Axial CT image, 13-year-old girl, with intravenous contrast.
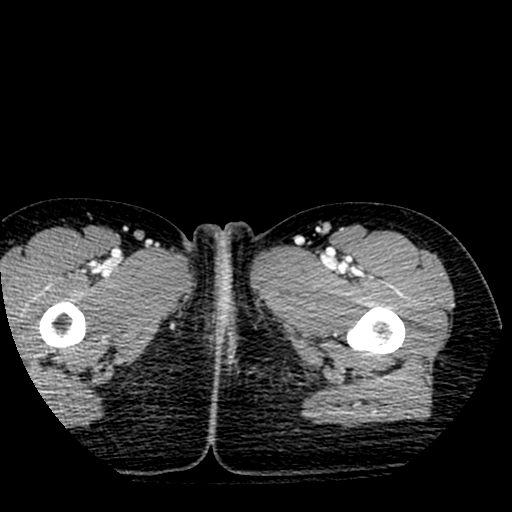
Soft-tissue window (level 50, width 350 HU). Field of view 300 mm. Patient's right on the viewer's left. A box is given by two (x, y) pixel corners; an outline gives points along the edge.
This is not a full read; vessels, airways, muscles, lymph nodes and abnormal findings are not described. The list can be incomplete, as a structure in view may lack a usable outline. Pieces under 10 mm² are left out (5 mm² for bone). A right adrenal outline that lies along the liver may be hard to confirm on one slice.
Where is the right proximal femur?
Outline (61, 302) (70, 302) (82, 313) (85, 321) (85, 332) (83, 338) (79, 342) (64, 347) (55, 347) (49, 345) (42, 338) (39, 325) (43, 314) (50, 307).
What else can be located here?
Left proximal femur: outline (373, 308) (389, 310) (395, 313) (403, 323) (403, 342) (393, 352) (374, 353) (367, 349) (355, 349) (350, 346) (346, 340) (347, 333)
Skin surface: outline (66, 197) (101, 198) (134, 204) (156, 212) (185, 232) (204, 222) (225, 224) (235, 220) (242, 220) (256, 230) (265, 230) (301, 210) (334, 202) (384, 202) (404, 206) (442, 224) (467, 249) (493, 295) (501, 328) (484, 371) (455, 416) (428, 445) (386, 475) (241, 485) (209, 456) (194, 467) (179, 472) (168, 483) (140, 483) (96, 456) (64, 426) (34, 384) (10, 328) (0, 282) (2, 221) (11, 212) (33, 202)